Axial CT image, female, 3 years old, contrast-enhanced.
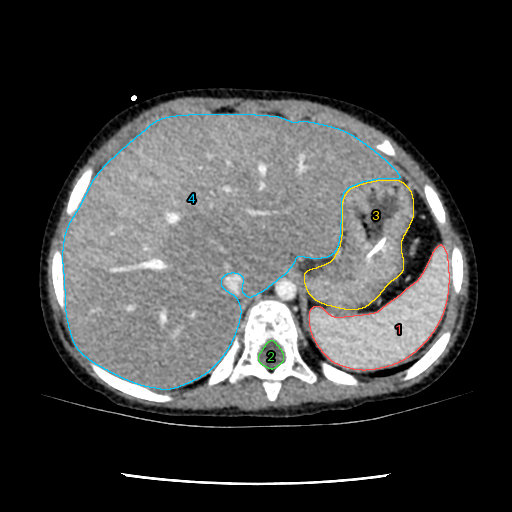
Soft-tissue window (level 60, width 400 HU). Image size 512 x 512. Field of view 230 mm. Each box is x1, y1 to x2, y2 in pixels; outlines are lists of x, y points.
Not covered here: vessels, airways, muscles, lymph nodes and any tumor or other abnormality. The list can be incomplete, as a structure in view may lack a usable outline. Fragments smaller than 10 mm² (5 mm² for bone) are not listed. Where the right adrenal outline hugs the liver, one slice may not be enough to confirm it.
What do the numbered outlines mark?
1: spleen
2: vertebral canal
3: stomach
4: liver
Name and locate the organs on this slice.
| Organ or tissue | Where |
|---|---|
| Liver | outline [188, 114, 269, 115, 292, 122, 308, 121, 338, 128, 373, 149, 400, 177, 363, 181, 343, 193, 339, 242, 331, 255, 321, 258, 298, 256, 284, 275, 251, 297, 242, 292, 243, 278, 239, 274, 226, 274, 221, 285, 237, 298, 241, 309, 231, 344, 205, 374, 178, 387, 160, 389, 124, 379, 95, 364, 77, 349, 66, 318, 62, 250, 68, 224, 102, 167, 156, 120] |
| Vertebral canal | outline [270, 340, 273, 340, 279, 346, 283, 353, 283, 361, 272, 369, 262, 365, 258, 360, 259, 353, 265, 344] |
| Stomach | outline [376, 180, 399, 180, 412, 194, 413, 217, 401, 241, 403, 270, 365, 307, 344, 309, 321, 303, 308, 293, 304, 273, 329, 262, 337, 252, 342, 234, 342, 201, 346, 192, 354, 186] |
| Spleen | outline [440, 244, 448, 260, 447, 300, 434, 331, 415, 352, 392, 365, 362, 370, 334, 363, 321, 351, 309, 326, 309, 311, 313, 306, 320, 306, 335, 317, 376, 312, 418, 279, 432, 252] |
| Bone | outline [56, 252, 59, 253, 62, 264, 62, 281, 64, 295, 62, 306, 57, 300, 51, 273, 52, 260]; x1=67 y1=170 x2=91 y2=213; outline [93, 365, 101, 368, 120, 379, 144, 387, 155, 394, 163, 396, 166, 395, 170, 399, 166, 401, 151, 401, 127, 394, 104, 381, 95, 372]; outline [267, 300, 284, 304, 289, 310, 297, 332, 297, 352, 315, 376, 315, 380, 309, 383, 294, 375, 288, 375, 278, 381, 280, 388, 273, 400, 268, 398, 263, 385, 264, 382, 273, 383, 275, 381, 272, 379, 250, 374, 232, 382, 230, 374, 210, 384, 213, 371, 236, 340, 238, 347, 233, 357, 232, 368, 237, 365, 245, 349, 245, 325, 250, 310, 261, 301] with a hole [269, 336, 280, 341, 287, 352, 286, 361, 272, 374, 263, 371, 255, 360, 256, 347]; x1=323 y1=364 x2=356 y2=385; x1=377 y1=140 x2=394 y2=155; outline [445, 333, 449, 333, 449, 339, 443, 351, 438, 357, 422, 372, 414, 377, 405, 379, 408, 370]; x1=424 y1=186 x2=445 y2=223; x1=451 y1=248 x2=463 y2=292 |
| Body surface (skin) | outline [204, 88, 294, 91, 360, 106, 398, 129, 436, 171, 451, 194, 471, 239, 477, 269, 477, 303, 461, 350, 432, 384, 407, 397, 307, 417, 180, 418, 117, 405, 86, 386, 67, 367, 48, 333, 40, 301, 42, 241, 58, 193, 90, 141, 120, 112, 161, 94] |